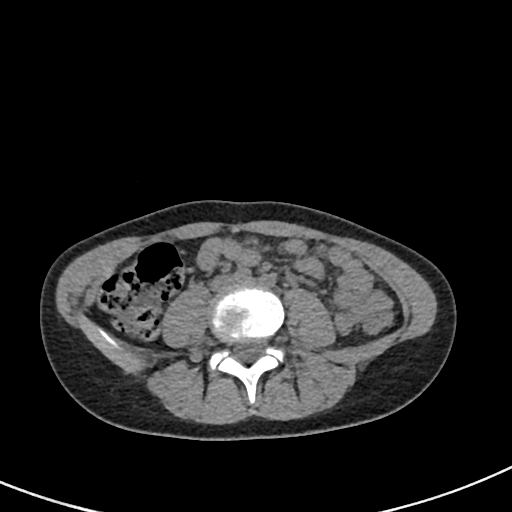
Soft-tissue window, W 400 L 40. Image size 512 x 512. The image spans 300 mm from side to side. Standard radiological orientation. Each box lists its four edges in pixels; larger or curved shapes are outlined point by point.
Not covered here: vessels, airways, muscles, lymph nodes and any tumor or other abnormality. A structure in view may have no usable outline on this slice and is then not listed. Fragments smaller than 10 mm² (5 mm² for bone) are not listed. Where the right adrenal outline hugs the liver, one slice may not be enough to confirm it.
Axial CT image, female aged 14.
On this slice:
The large bowel is at outline (159, 240) (169, 240) (178, 247) (185, 263) (185, 282) (163, 304) (157, 338) (150, 342) (137, 341) (122, 334) (111, 323) (98, 307) (96, 297) (102, 282) (111, 272) (144, 246); left=362, top=309, right=394, bottom=334. Small bowel at left=195, top=236, right=261, bottom=271; outline (290, 239) (302, 240) (310, 250) (320, 242) (329, 248) (338, 245) (347, 249) (354, 258) (362, 262) (365, 270) (374, 276) (374, 289) (383, 291) (393, 301) (393, 306) (368, 312) (347, 335) (342, 336) (334, 323) (337, 307) (332, 294) (334, 288) (338, 286) (336, 280) (344, 270) (321, 258) (325, 271) (323, 281) (297, 271) (293, 267) (294, 254) (282, 255) (277, 252) (279, 244). Bone: outline (269, 349) (279, 351) (281, 353) (281, 357) (274, 367) (265, 370) (258, 377) (255, 385) (255, 397) (252, 401) (249, 398) (246, 386) (241, 379) (236, 375) (223, 371) (216, 366) (213, 367) (210, 363) (212, 357) (215, 354) (226, 354) (228, 357) (236, 361) (243, 367) (250, 368) (262, 358); left=217, top=289, right=283, bottom=336. The body surface (skin) is at outline (199, 200) (274, 201) (314, 208) (382, 234) (429, 260) (449, 284) (456, 308) (453, 342) (435, 378) (415, 399) (385, 417) (342, 429) (293, 437) (208, 441) (150, 435) (116, 427) (84, 409) (59, 381) (44, 349) (40, 299) (49, 269) (64, 251) (98, 232) (169, 206).